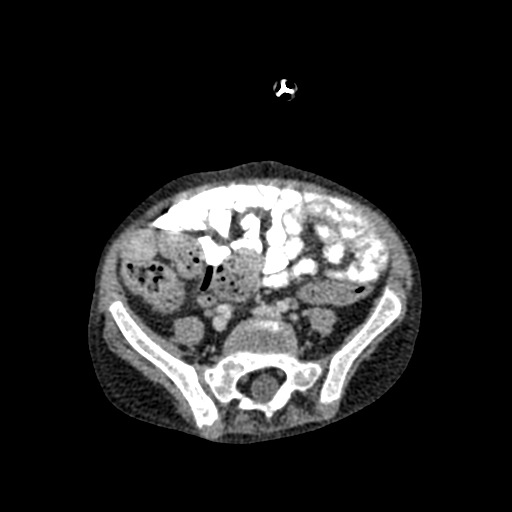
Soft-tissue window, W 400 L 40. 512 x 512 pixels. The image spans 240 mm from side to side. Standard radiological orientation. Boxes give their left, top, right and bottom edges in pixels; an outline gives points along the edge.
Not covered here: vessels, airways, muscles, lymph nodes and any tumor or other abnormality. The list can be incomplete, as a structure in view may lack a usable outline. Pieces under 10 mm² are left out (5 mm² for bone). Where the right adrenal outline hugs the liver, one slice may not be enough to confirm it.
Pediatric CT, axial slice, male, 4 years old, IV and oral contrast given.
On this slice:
Small intestine at outline (232, 181) (323, 192) (352, 202) (372, 219) (385, 236) (389, 247) (387, 270) (374, 284) (315, 274) (296, 286) (276, 291) (260, 286) (263, 261) (255, 248) (237, 247) (213, 265) (206, 262) (198, 239) (205, 235) (203, 230) (166, 228) (157, 233) (154, 257) (133, 260) (119, 256) (121, 244) (135, 229) (159, 217) (175, 201) with a hole (247, 206) (260, 206) (271, 211) (272, 225) (265, 233) (265, 253) (259, 238) (260, 220) (252, 212) (239, 222) (242, 235) (224, 246) (218, 246) (205, 232) (203, 220) (207, 217) (215, 230) (226, 238) (231, 212) (235, 209) (240, 213) with a hole (307, 221) (314, 224) (314, 230) (323, 243) (322, 262) (304, 252) (305, 242) (300, 230). Large intestine at outline (161, 230) (181, 232) (195, 238) (201, 245) (205, 263) (210, 266) (218, 265) (238, 248) (255, 250) (262, 262) (258, 290) (245, 303) (220, 300) (201, 309) (196, 301) (200, 276) (189, 281) (180, 278) (184, 299) (178, 309) (172, 313) (151, 309) (141, 296) (134, 295) (126, 287) (120, 276) (120, 266) (122, 259) (156, 260) (168, 265) (170, 262) (157, 249); outline (319, 279) (331, 279) (353, 285) (361, 283) (367, 284) (372, 287) (372, 290) (363, 299) (345, 307) (332, 303) (313, 305) (296, 297) (295, 294) (301, 287) (309, 282). Bones: outline (116, 301) (121, 303) (137, 326) (155, 344) (194, 369) (201, 389) (216, 409) (217, 417) (210, 425) (202, 424) (199, 426) (197, 424) (189, 402) (174, 381) (127, 340) (109, 308); outline (238, 352) (263, 355) (286, 354) (300, 364) (318, 365) (321, 373) (312, 385) (304, 389) (293, 389) (284, 404) (273, 409) (271, 414) (267, 415) (263, 409) (258, 407) (250, 409) (240, 407) (241, 401) (237, 397) (233, 397) (228, 402) (220, 400) (205, 379) (206, 370) (212, 369) (229, 355) with a hole (264, 365) (280, 367) (287, 374) (287, 380) (268, 404) (269, 408) (254, 404) (235, 388) (235, 383) (241, 375); outline (386, 289) (392, 292) (398, 299) (400, 304) (399, 313) (376, 334) (351, 361) (345, 373) (339, 396) (328, 402) (321, 401) (322, 389) (330, 371) (332, 358) (350, 342) (368, 322) (385, 294). The skin surface is at outline (255, 161) (288, 164) (337, 182) (375, 204) (399, 228) (413, 250) (421, 279) (420, 322) (409, 361) (393, 385) (370, 404) (333, 423) (288, 437) (252, 443) (224, 443) (132, 417) (106, 396) (90, 356) (88, 321) (101, 252) (126, 215) (164, 184) (187, 174).